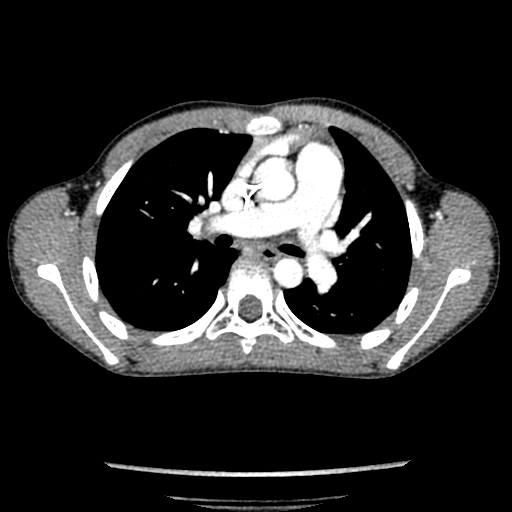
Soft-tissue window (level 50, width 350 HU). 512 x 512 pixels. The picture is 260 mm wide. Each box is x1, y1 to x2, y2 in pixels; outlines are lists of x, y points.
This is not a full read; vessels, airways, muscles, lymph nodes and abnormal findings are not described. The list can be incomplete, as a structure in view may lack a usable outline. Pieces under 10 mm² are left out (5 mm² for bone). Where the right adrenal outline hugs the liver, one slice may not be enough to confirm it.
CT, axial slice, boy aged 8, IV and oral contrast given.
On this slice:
| Organ or tissue | Where |
|---|---|
| Right lung | outline [197, 129, 250, 138, 218, 197, 214, 196, 214, 173, 211, 169, 205, 177, 205, 192, 195, 198, 183, 190, 167, 189, 196, 208, 185, 227, 192, 240, 216, 246, 220, 236, 228, 236, 231, 240, 228, 247, 234, 250, 236, 257, 230, 263, 212, 303, 199, 317, 177, 329, 148, 329, 125, 319, 102, 288, 96, 262, 100, 224, 112, 197, 143, 156, 169, 138] with a hole [139, 207, 146, 209, 154, 218, 151, 220, 140, 213] with a hole [196, 256, 200, 260, 200, 270, 190, 276, 189, 267] |
| Heart | outline [300, 139, 327, 142, 341, 161, 344, 188, 337, 215, 325, 228, 310, 235, 288, 237, 261, 231, 244, 221, 225, 203, 224, 191, 251, 156, 276, 142] |
| Spinal canal | x1=239 y1=296 x2=261 y2=319 |
| Esophagus | x1=259 y1=247 x2=278 y2=262 |
| Left lung | outline [335, 128, 359, 143, 389, 179, 403, 206, 409, 230, 411, 251, 403, 293, 386, 315, 364, 330, 316, 329, 290, 308, 284, 295, 308, 279, 314, 285, 315, 293, 325, 297, 338, 282, 338, 267, 349, 261, 348, 249, 372, 219, 370, 209, 344, 234, 336, 229, 347, 190, 344, 155, 331, 131] |
| Bones | outline [43, 264, 53, 264, 57, 268, 63, 288, 71, 305, 95, 338, 117, 359, 114, 363, 109, 363, 106, 360, 99, 346, 75, 319, 61, 290, 53, 282, 41, 277, 38, 274, 38, 267]; x1=82 y1=258 x2=97 y2=299; outline [127, 163, 129, 163, 129, 167, 123, 178, 116, 187, 104, 208, 100, 212, 98, 212, 96, 210, 96, 207, 100, 194, 113, 175]; x1=100 y1=312 x2=126 y2=338; outline [238, 271, 251, 279, 257, 276, 267, 280, 273, 298, 272, 311, 281, 320, 283, 318, 275, 304, 280, 292, 292, 314, 313, 330, 328, 337, 332, 345, 314, 345, 302, 340, 293, 330, 293, 338, 287, 342, 270, 333, 256, 335, 253, 338, 254, 343, 246, 344, 250, 347, 247, 352, 242, 345, 245, 338, 233, 331, 225, 331, 211, 339, 204, 330, 192, 340, 177, 344, 161, 345, 155, 342, 164, 334, 186, 328, 196, 322, 214, 304, 220, 292, 224, 302, 212, 318, 215, 320, 228, 307, 230, 282] with a hole [247, 293, 252, 293, 262, 301, 262, 316, 250, 324, 237, 315, 238, 301]; x1=248 y1=116 x2=279 y2=134; x1=362 y1=330 x2=388 y2=349; outline [457, 268, 467, 270, 470, 274, 469, 278, 465, 282, 458, 283, 452, 286, 446, 292, 431, 322, 408, 348, 399, 364, 396, 367, 389, 367, 388, 362, 394, 354, 408, 343, 419, 332, 427, 321, 444, 292, 448, 276, 454, 269]; x1=396 y1=289 x2=417 y2=322; x1=407 y1=203 x2=423 y2=254 |
| Skin surface | outline [301, 97, 340, 100, 375, 116, 407, 143, 432, 174, 473, 195, 493, 218, 499, 238, 499, 274, 493, 295, 470, 324, 437, 350, 405, 371, 378, 379, 291, 373, 132, 377, 109, 371, 81, 354, 57, 336, 20, 299, 10, 275, 6, 242, 14, 214, 31, 195, 81, 173, 126, 127, 168, 106, 195, 100, 268, 103] |